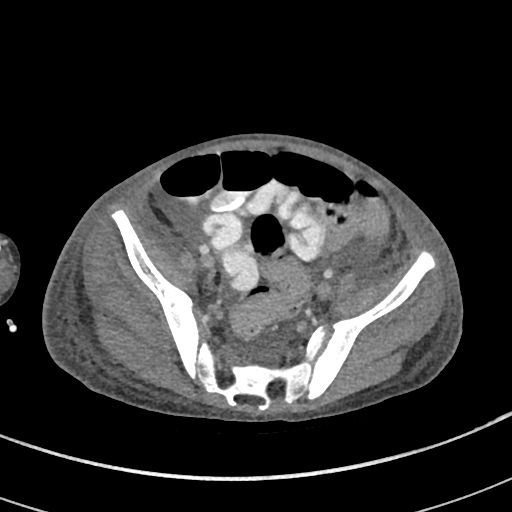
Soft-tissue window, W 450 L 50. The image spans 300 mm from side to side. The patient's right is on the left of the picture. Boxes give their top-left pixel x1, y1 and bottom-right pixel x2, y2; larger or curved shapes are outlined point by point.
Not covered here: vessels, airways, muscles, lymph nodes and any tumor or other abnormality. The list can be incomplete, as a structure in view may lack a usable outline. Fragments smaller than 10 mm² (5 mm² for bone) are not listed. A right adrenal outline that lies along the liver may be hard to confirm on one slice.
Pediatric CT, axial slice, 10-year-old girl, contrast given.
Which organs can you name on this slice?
Large bowel, small bowel and rectum.
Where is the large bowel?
Outline [222, 149, 298, 152, 337, 166, 356, 178, 371, 181, 389, 208, 387, 236, 382, 240, 354, 238, 340, 252, 322, 256, 329, 231, 321, 211, 295, 189, 275, 179, 248, 192, 216, 190, 203, 204, 181, 201, 160, 188, 160, 173, 177, 160]; outline [261, 214, 271, 214, 279, 221, 287, 249, 307, 266, 311, 278, 309, 295, 298, 313, 291, 319, 271, 325, 268, 324, 268, 314, 261, 307, 238, 304, 241, 294, 251, 291, 260, 282, 261, 276, 250, 240, 250, 228, 255, 218].
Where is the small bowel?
Outline [272, 180, 293, 189, 319, 210, 327, 228, 327, 237, 319, 256, 304, 261, 289, 250, 284, 227, 274, 214, 265, 212, 257, 215, 250, 224, 248, 237, 259, 281, 252, 289, 239, 292, 231, 287, 219, 257, 204, 240, 202, 221, 210, 211, 208, 202, 215, 192, 250, 193].
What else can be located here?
- Rectum: outline [237, 306, 253, 306, 260, 308, 267, 315, 267, 324, 264, 330, 259, 335, 252, 338, 243, 338, 238, 336, 233, 331, 230, 321, 230, 315, 232, 309]
- Bone: outline [118, 210, 127, 217, 154, 267, 191, 300, 191, 312, 198, 331, 196, 355, 204, 343, 212, 357, 215, 383, 221, 390, 235, 384, 234, 367, 247, 366, 287, 370, 307, 363, 310, 366, 309, 384, 315, 363, 335, 331, 334, 324, 357, 317, 381, 302, 422, 252, 432, 257, 434, 265, 399, 305, 360, 330, 335, 377, 318, 396, 310, 399, 310, 391, 306, 387, 301, 395, 288, 402, 288, 381, 275, 376, 265, 385, 264, 392, 269, 400, 266, 408, 259, 407, 266, 404, 263, 396, 244, 392, 236, 393, 232, 398, 235, 404, 231, 405, 222, 393, 206, 389, 197, 370, 193, 377, 187, 371, 160, 301, 131, 264, 120, 229, 112, 217]; outline [319, 327, 321, 327, 324, 333, 319, 347, 313, 357, 310, 359, 307, 355, 308, 342, 312, 334]
- Body surface (skin): x1=1 y1=234 x2=20 y2=303; outline [249, 133, 304, 138, 356, 158, 405, 193, 440, 233, 457, 271, 463, 323, 453, 355, 427, 384, 375, 405, 323, 419, 301, 422, 221, 421, 168, 415, 118, 401, 92, 390, 52, 358, 42, 330, 46, 288, 60, 252, 91, 205, 112, 187, 147, 166, 212, 140]